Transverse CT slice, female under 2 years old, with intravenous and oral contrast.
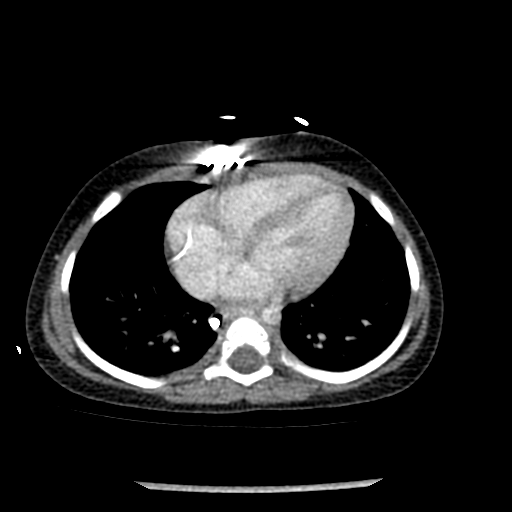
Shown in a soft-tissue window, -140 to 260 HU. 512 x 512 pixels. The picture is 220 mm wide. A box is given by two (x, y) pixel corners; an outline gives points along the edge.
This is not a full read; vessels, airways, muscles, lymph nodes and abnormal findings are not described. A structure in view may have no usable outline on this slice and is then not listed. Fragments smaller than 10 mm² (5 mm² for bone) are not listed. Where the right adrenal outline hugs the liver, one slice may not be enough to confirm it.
Outlined structures:
| Structure | Location |
|---|---|
| Right lung | outline (164, 182) (192, 182) (202, 187) (171, 211) (163, 228) (161, 245) (167, 270) (179, 287) (210, 307) (205, 320) (215, 338) (194, 361) (151, 373) (113, 363) (86, 341) (72, 311) (70, 280) (76, 258) (95, 225) (135, 191) with a hole (170, 327) (178, 333) (181, 342) (179, 353) (172, 354) (159, 340) (151, 348) (146, 345) (154, 333); 31.9 cm² |
| Heart | outline (294, 173) (329, 178) (347, 192) (353, 204) (347, 243) (323, 281) (305, 295) (281, 301) (215, 304) (196, 299) (188, 293) (176, 278) (167, 251) (167, 227) (177, 208) (194, 195) (221, 185); 36.6 cm² |
| Esophagus | (208, 310)-(230, 330) |
| Spinal canal | (230, 344)-(261, 375) |
| Left lung | outline (352, 191) (370, 204) (399, 242) (409, 277) (409, 297) (399, 329) (381, 351) (354, 367) (327, 369) (308, 364) (297, 356) (282, 338) (281, 323) (283, 310) (311, 295) (343, 259) (350, 245) (355, 219); 23.6 cm² |
| Bones | (61, 252)-(74, 291); outline (75, 337) (78, 337) (91, 351) (109, 364) (138, 376) (151, 380) (160, 381) (162, 382) (162, 384) (154, 388) (145, 388) (127, 382) (112, 375) (95, 364) (82, 351); (93, 193)-(119, 220); outline (245, 316) (255, 320) (264, 329) (267, 334) (266, 340) (269, 345) (269, 350) (263, 355) (252, 345) (244, 343) (236, 347) (225, 362) (232, 370) (239, 374) (251, 374) (265, 365) (269, 366) (272, 372) (248, 385) (224, 375) (218, 375) (207, 379) (204, 375) (204, 371) (220, 363) (222, 357) (222, 344) (227, 339) (226, 333) (229, 327) (235, 320); outline (405, 326) (407, 326) (407, 330) (402, 341) (385, 361) (367, 373) (344, 383) (332, 383) (311, 377) (294, 368) (292, 365) (288, 365) (282, 359) (283, 355) (287, 360) (313, 370) (334, 373) (348, 372) (359, 368) (378, 357) (390, 346); (371, 195)-(393, 223); (406, 247)-(419, 290) |
| Skin surface | outline (292, 131) (313, 132) (333, 138) (366, 157) (394, 187) (425, 235) (439, 272) (443, 315) (435, 352) (414, 382) (388, 397) (343, 407) (201, 415) (101, 403) (69, 391) (43, 370) (34, 358) (26, 336) (25, 315) (30, 286) (58, 221) (93, 176) (130, 153) (159, 144) (231, 141) |